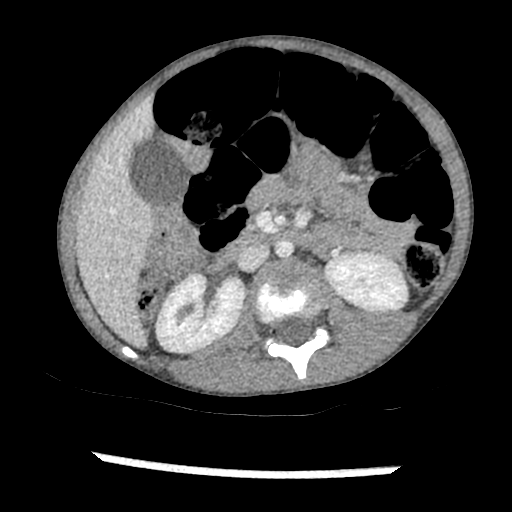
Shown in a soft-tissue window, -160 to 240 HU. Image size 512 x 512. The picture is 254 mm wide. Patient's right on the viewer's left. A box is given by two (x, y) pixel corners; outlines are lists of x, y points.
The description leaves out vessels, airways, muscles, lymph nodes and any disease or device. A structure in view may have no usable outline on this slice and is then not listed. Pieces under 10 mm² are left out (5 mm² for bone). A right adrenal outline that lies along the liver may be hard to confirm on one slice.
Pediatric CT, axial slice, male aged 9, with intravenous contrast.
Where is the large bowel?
At (136, 266)-(169, 329); outline (244, 45) (314, 52) (349, 64) (384, 81) (416, 114) (443, 158) (454, 195) (451, 250) (443, 274) (432, 287) (427, 290) (416, 288) (402, 267) (402, 251) (412, 236) (414, 225) (377, 217) (367, 204) (369, 180) (363, 167) (355, 160) (331, 154) (311, 139) (296, 141) (284, 168) (277, 173) (264, 174) (250, 189) (243, 204) (237, 204) (222, 216) (200, 224) (186, 219) (180, 201) (190, 174) (206, 167) (211, 151) (182, 141) (158, 127) (152, 113) (155, 91) (164, 80) (186, 66) (219, 51).
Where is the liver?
Outline (149, 95) (153, 97) (151, 116) (155, 131) (151, 137) (143, 138) (131, 147) (125, 165) (127, 182) (150, 215) (135, 291) (135, 307) (147, 339) (147, 347) (141, 349) (117, 335) (103, 321) (90, 300) (80, 276) (76, 230) (82, 197) (100, 150) (125, 116).
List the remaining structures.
- Gallbladder: outline (147, 139) (163, 140) (172, 145) (182, 156) (189, 173) (185, 190) (180, 199) (164, 208) (154, 208) (145, 203) (132, 188) (128, 177) (128, 163) (132, 149) (137, 143)
- Small bowel: outline (303, 140) (311, 141) (338, 160) (352, 161) (362, 168) (367, 178) (365, 205) (378, 220) (412, 225) (411, 234) (401, 248) (399, 264) (372, 249) (337, 249) (326, 233) (314, 229) (313, 226) (323, 216) (307, 205) (273, 204) (256, 212) (253, 231) (236, 237) (198, 271) (190, 271) (173, 281) (163, 264) (142, 268) (156, 210) (177, 204) (181, 215) (192, 226) (220, 219) (235, 207) (244, 206) (251, 190) (266, 175) (281, 174) (296, 143); outline (164, 133) (186, 144) (209, 150) (210, 154) (205, 167) (202, 170) (191, 172) (181, 152) (170, 142) (163, 139)
- Right kidney: outline (194, 272) (207, 279) (202, 295) (206, 304) (223, 279) (229, 276) (242, 280) (246, 290) (245, 301) (237, 323) (222, 337) (193, 353) (171, 353) (164, 350) (156, 338) (156, 318) (168, 293)
- Duodenum: outline (290, 228) (307, 229) (325, 235) (332, 245) (329, 257) (322, 260) (310, 250) (304, 249) (289, 241) (271, 244) (255, 243) (244, 248) (231, 264) (217, 273) (211, 275) (207, 272) (206, 269) (208, 265) (238, 238) (247, 234) (269, 234)
- Vertebral canal: (276, 316)-(310, 344)
- Left kidney: outline (350, 251) (371, 251) (392, 260) (407, 283) (409, 296) (405, 305) (390, 311) (369, 311) (339, 296) (326, 278) (324, 268) (336, 255)
- Bone: (122, 347)-(135, 357); outline (265, 284) (269, 287) (269, 293) (271, 295) (276, 294) (283, 298) (286, 298) (295, 290) (301, 291) (306, 296) (303, 306) (298, 311) (284, 313) (282, 315) (275, 316) (268, 321) (264, 320) (262, 318) (263, 313) (260, 308) (258, 298) (261, 289); outline (318, 329) (322, 329) (325, 331) (327, 339) (325, 344) (315, 350) (309, 357) (305, 369) (305, 376) (302, 378) (298, 376) (292, 365) (285, 358) (281, 356) (270, 355) (268, 352) (268, 341) (271, 341) (276, 344) (297, 348) (313, 339) (316, 336) (316, 331)
- Body surface (skin): outline (269, 37) (301, 38) (347, 50) (404, 82) (425, 98) (448, 125) (467, 168) (473, 208) (471, 238) (461, 273) (441, 305) (421, 330) (379, 367) (343, 383) (304, 391) (249, 397) (207, 395) (170, 385) (131, 366) (90, 334) (70, 302) (60, 271) (58, 213) (66, 183) (82, 153) (110, 116) (138, 88) (191, 55)